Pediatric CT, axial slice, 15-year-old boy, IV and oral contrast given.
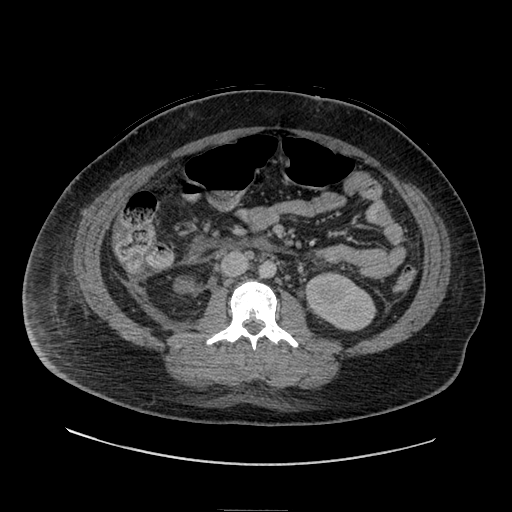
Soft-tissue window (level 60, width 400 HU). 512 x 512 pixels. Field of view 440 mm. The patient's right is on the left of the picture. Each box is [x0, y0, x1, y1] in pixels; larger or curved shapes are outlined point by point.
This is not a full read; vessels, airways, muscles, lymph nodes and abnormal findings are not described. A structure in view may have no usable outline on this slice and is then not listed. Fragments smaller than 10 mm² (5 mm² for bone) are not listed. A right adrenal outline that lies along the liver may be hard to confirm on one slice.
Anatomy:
Large intestine: outline 139,190 149,190 157,197 159,201 152,219 155,238 170,249 174,258 167,268 149,269 138,279 129,277 115,257 111,246 111,229 118,211 129,197; outline 257,132 314,140 354,158 356,167 337,185 309,189 287,181 278,163 273,161 261,170 231,210 215,208 203,188 183,174 181,163 193,154; outline 406,265 412,266 415,269 415,275 405,290 401,292 394,292 392,290 394,284 401,271; 86.6 cm²
Right kidney: outline 183,276 192,279 195,282 195,287 185,295 176,296 174,294 173,284 178,278; 2.6 cm²
Small intestine: outline 185,181 189,181 200,187 202,194 198,200 194,202 189,202 180,195 180,187; outline 325,191 342,194 346,197 347,202 337,209 319,213 314,217 289,213 281,214 273,225 259,232 250,231 248,224 232,212 238,208 249,209 254,205 270,206 277,202 292,199 311,200 313,197 317,197; outline 358,169 372,174 380,182 381,199 393,221 401,227 405,239 402,244 406,251 405,258 396,270 381,279 361,275 356,264 328,263 314,253 314,250 318,248 337,244 363,250 381,249 387,252 392,250 393,246 383,234 382,227 368,222 364,217 364,212 372,200 356,192 350,194 344,192 343,183; 45.6 cm²
Duodenum: outline 259,234 261,234 270,244 285,248 289,252 274,252 260,249 250,245 248,243 248,239 251,236; 2.9 cm²
Left kidney: outline 327,273 339,274 349,279 369,295 375,311 370,321 363,327 359,329 342,328 330,323 313,311 307,299 306,286 316,276; 21.0 cm²
Bones: outline 246,282 263,284 273,292 276,299 275,322 296,341 296,346 284,339 274,342 265,335 260,336 256,340 254,349 250,339 243,335 234,341 219,339 210,344 207,343 211,337 224,330 231,323 230,301 232,295 238,287 with a hole 250,317 260,319 265,324 254,336 242,326 242,322
Skin surface: outline 246,88 307,92 367,108 400,128 433,160 456,191 479,243 485,298 461,368 454,380 439,393 388,413 325,425 268,427 262,424 194,423 149,415 87,393 52,373 35,353 22,314 24,273 38,233 64,189 83,168 143,120 193,98